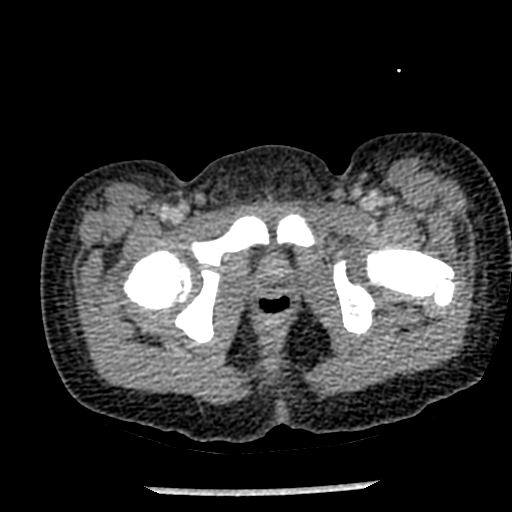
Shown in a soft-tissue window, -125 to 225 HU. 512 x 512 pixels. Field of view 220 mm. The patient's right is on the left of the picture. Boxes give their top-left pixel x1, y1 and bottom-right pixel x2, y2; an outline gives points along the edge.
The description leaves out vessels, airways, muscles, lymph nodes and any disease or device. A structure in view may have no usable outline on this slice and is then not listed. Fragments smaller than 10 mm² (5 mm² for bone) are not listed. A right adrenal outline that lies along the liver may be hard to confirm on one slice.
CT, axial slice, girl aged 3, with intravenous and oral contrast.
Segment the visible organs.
[{"structure": "right proximal femur", "location": ["outline [164, 250, 173, 253, 189, 266, 192, 276, 191, 290, 187, 299, 182, 303, 163, 309, 147, 308, 128, 296, 124, 284, 137, 261, 155, 251]"]},
{"structure": "rectum", "location": ["outline [257, 285, 289, 286, 296, 288, 298, 291, 298, 304, 284, 352, 273, 360, 269, 359, 261, 351, 250, 316, 248, 297, 250, 290]"]},
{"structure": "left proximal femur", "location": ["outline [400, 249, 422, 252, 453, 268, 456, 286, 453, 299, 448, 305, 436, 304, 429, 295, 420, 296, 382, 287, 371, 280, 367, 272, 369, 253, 374, 250]"]},
{"structure": "other bones", "location": ["outline [203, 270, 215, 272, 219, 275, 219, 279, 212, 308, 211, 323, 213, 335, 206, 342, 197, 342, 178, 327, 175, 320, 177, 316, 200, 293, 203, 286, 203, 277, 201, 274]", "outline [246, 216, 253, 216, 265, 225, 268, 234, 267, 243, 254, 243, 237, 251, 226, 251, 221, 255, 219, 265, 217, 266, 201, 263, 198, 260, 192, 249, 192, 244, 194, 242, 216, 240, 228, 232, 238, 219]", "x1=277 y1=214 x2=314 y2=246", "outline [341, 261, 345, 263, 345, 275, 348, 281, 353, 285, 358, 285, 363, 288, 374, 303, 371, 310, 371, 323, 364, 332, 359, 334, 349, 331, 344, 326, 342, 318, 339, 297, 333, 279, 334, 266]"]},
{"structure": "skin surface", "location": ["outline [408, 131, 444, 134, 470, 148, 488, 169, 510, 211, 510, 304, 489, 359, 472, 384, 409, 418, 380, 427, 334, 434, 279, 429, 240, 444, 200, 442, 119, 421, 91, 411, 71, 395, 56, 371, 44, 334, 40, 266, 53, 212, 76, 179, 99, 166, 130, 159, 152, 160, 179, 173, 192, 174, 223, 156, 262, 145, 299, 148, 335, 166, 344, 163, 359, 146, 372, 138]"]}]